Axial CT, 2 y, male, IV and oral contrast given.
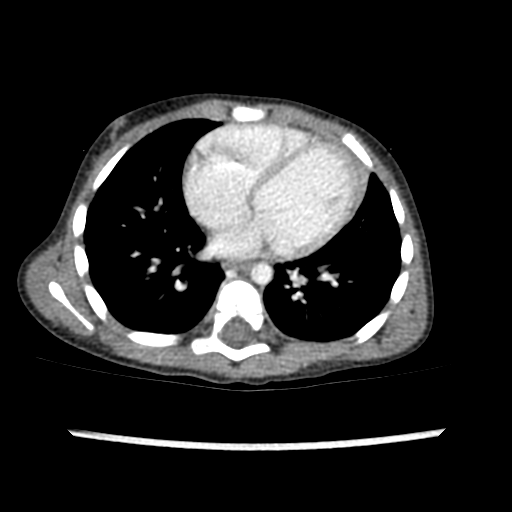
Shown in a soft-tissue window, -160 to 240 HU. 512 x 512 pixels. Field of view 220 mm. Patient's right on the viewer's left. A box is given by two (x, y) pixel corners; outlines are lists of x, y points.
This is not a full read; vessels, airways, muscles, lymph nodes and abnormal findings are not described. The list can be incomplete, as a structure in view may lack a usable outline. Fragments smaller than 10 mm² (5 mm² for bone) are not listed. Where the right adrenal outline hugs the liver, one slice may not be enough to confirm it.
Outlined structures:
- Vertebral canal: outline (232, 319) (242, 320) (248, 326) (251, 332) (251, 337) (246, 344) (241, 346) (231, 346) (223, 340) (222, 330) (226, 323)
- Right lung: outline (185, 119) (206, 119) (218, 124) (202, 135) (188, 152) (183, 163) (181, 190) (187, 211) (205, 238) (192, 257) (201, 263) (217, 264) (223, 278) (211, 305) (189, 329) (180, 332) (135, 329) (120, 322) (110, 312) (92, 281) (84, 242) (86, 216) (100, 186) (134, 145) (162, 126)
- Left lung: outline (372, 176) (389, 197) (399, 234) (399, 269) (387, 299) (370, 319) (341, 337) (323, 337) (305, 330) (290, 333) (281, 329) (266, 307) (266, 288) (275, 284) (288, 292) (292, 303) (298, 302) (303, 306) (306, 320) (310, 302) (304, 288) (313, 282) (324, 282) (335, 290) (340, 286) (342, 273) (332, 271) (330, 262) (317, 264) (315, 272) (310, 274) (306, 273) (306, 267) (300, 261) (324, 247) (351, 222) (364, 201)
- Heart: outline (242, 123) (286, 126) (322, 138) (334, 145) (354, 168) (358, 185) (353, 209) (340, 228) (317, 247) (288, 260) (237, 260) (225, 255) (192, 217) (183, 188) (184, 168) (192, 150) (209, 132) (225, 125)
- Esophagus: (227, 262)-(251, 278)
- Bone: outline (50, 282) (55, 282) (59, 285) (70, 305) (91, 324) (91, 329) (89, 329) (70, 309) (52, 295) (49, 290); (72, 205)-(85, 235); (74, 246)-(88, 275); (85, 286)-(106, 319); outline (125, 147) (126, 149) (105, 178) (97, 187) (94, 188) (93, 184) (102, 168) (121, 149); (128, 332)-(175, 346); outline (235, 280) (248, 283) (257, 292) (261, 305) (261, 325) (258, 329) (254, 329) (242, 316) (236, 314) (222, 326) (216, 336) (222, 343) (235, 350) (254, 344) (265, 344) (268, 350) (239, 360) (231, 359) (218, 351) (195, 353) (192, 343) (195, 340) (206, 339) (212, 335) (215, 315) (219, 312) (216, 305) (223, 285); (233, 107)-(263, 121); (342, 134)-(371, 166); (356, 313)-(387, 342); (390, 189)-(404, 223); (391, 272)-(408, 302); (401, 235)-(413, 263)
- Body surface (skin): outline (202, 93) (267, 96) (308, 104) (360, 126) (389, 152) (413, 199) (431, 269) (433, 316) (429, 331) (417, 348) (385, 364) (312, 379) (259, 385) (221, 384) (154, 374) (110, 363) (64, 342) (32, 315) (19, 291) (21, 266) (58, 219) (79, 167) (97, 137) (114, 120) (132, 110) (169, 98)